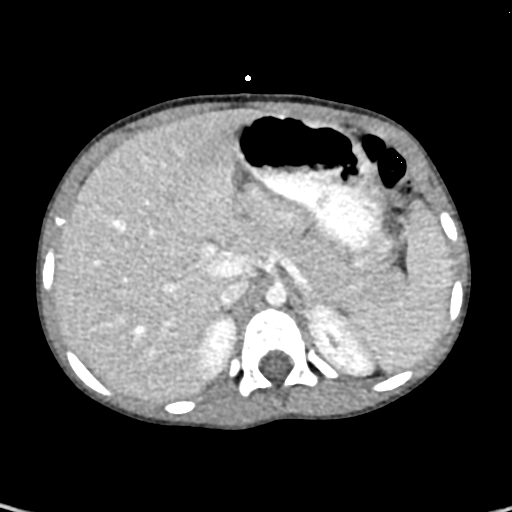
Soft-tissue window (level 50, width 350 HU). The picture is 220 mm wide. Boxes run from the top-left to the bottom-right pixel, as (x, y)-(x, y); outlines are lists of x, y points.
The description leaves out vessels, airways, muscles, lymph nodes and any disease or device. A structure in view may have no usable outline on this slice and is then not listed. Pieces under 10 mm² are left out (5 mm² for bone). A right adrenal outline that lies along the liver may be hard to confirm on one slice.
CT, axial slice, 2 y, girl, contrast given.
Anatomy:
Spinal canal: (258, 350)-(293, 384)
Liver: outline (238, 109) (263, 110) (242, 121) (230, 139) (237, 166) (233, 203) (236, 212) (234, 235) (239, 251) (210, 262) (205, 266) (205, 272) (213, 278) (245, 275) (249, 287) (239, 301) (207, 324) (197, 340) (193, 362) (204, 386) (200, 393) (169, 401) (149, 401) (120, 393) (102, 382) (72, 353) (56, 320) (54, 275) (70, 206) (95, 165) (134, 134) (184, 116) with a hole (207, 234) (215, 236) (224, 245) (212, 259) (205, 258) (200, 248) (200, 241)
Spleen: outline (417, 200) (424, 201) (433, 214) (451, 257) (453, 280) (448, 312) (443, 332) (432, 348) (413, 365) (390, 372) (382, 366) (370, 344) (347, 316) (395, 302) (405, 294) (410, 277) (405, 225) (412, 204)
Stomach: outline (266, 113) (329, 122) (345, 129) (353, 137) (389, 207) (385, 230) (374, 249) (358, 257) (340, 250) (326, 238) (310, 207) (268, 188) (241, 164) (233, 149) (234, 134) (246, 121)
Pancreas: outline (242, 220) (313, 239) (327, 247) (354, 274) (374, 274) (398, 267) (403, 272) (405, 288) (396, 299) (356, 310) (341, 309) (327, 302) (313, 302) (307, 278) (290, 259) (275, 250) (257, 253) (241, 247) (237, 226)
Duodenum: (202, 238)-(221, 257)
Small intestine: outline (246, 180) (307, 208) (324, 239) (338, 252) (354, 259) (364, 258) (377, 249) (388, 234) (399, 244) (397, 259) (377, 271) (355, 272) (348, 268) (323, 241) (243, 216) (236, 205) (236, 192)
Large intestine: outline (358, 131) (374, 132) (388, 138) (407, 156) (409, 160) (408, 170) (417, 187) (418, 196) (408, 205) (408, 213) (405, 219) (396, 219) (391, 215) (390, 200) (358, 141) (356, 133)
Right kidney: (196, 314)-(237, 380)
Left kidney: outline (321, 304) (338, 311) (370, 349) (376, 361) (375, 369) (370, 375) (363, 377) (345, 375) (334, 368) (320, 353) (310, 334) (308, 320) (310, 311)
Bones: (43, 252)-(54, 288); outline (68, 352) (70, 352) (85, 367) (109, 392) (109, 394) (104, 394) (93, 389) (77, 375) (69, 362); (166, 401)-(194, 413); (230, 359)-(239, 375); outline (268, 309) (283, 312) (294, 321) (304, 343) (306, 365) (315, 376) (316, 382) (313, 385) (304, 383) (286, 385) (285, 381) (294, 367) (294, 361) (289, 354) (275, 348) (268, 350) (258, 361) (258, 370) (270, 385) (257, 387) (247, 395) (243, 395) (240, 392) (240, 384) (244, 376) (242, 350) (246, 327) (256, 314); (308, 350)-(337, 377); (374, 371)-(411, 391); (440, 213)-(456, 240); (450, 282)-(462, 319)
Skin surface: outline (242, 92) (322, 98) (365, 108) (392, 120) (424, 149) (455, 204) (467, 239) (471, 270) (469, 301) (462, 327) (437, 369) (414, 389) (382, 407) (346, 418) (286, 419) (233, 430) (149, 423) (118, 413) (86, 395) (62, 370) (46, 341) (36, 304) (36, 252) (46, 208) (73, 159) (103, 129) (146, 107) (185, 96)